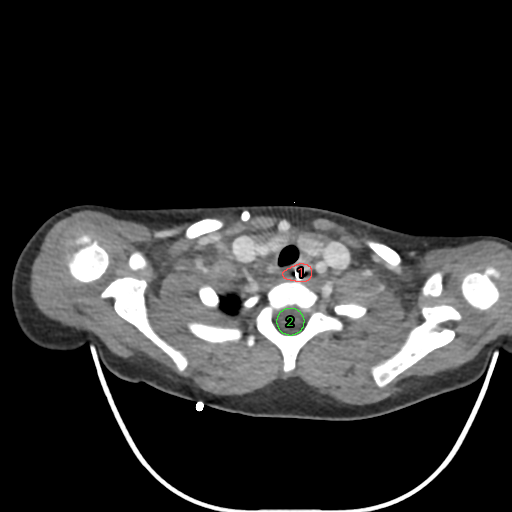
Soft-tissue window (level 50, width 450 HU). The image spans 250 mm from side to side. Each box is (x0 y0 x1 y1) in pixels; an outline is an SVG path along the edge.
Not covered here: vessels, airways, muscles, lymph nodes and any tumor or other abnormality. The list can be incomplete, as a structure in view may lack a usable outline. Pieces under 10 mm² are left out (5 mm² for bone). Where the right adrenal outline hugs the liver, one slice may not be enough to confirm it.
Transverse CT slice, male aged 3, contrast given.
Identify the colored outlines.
1: esophagus
2: spinal canal
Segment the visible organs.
| Organ or tissue | Where |
|---|---|
| Right lung | (221 296 238 313) |
| Spinal canal | outline M285 308L297 309L300 311L304 319L303 327L301 330L292 335L282 333L279 330L276 323V319L279 312Z |
| Esophagus | outline M299 263L307 264L310 266L311 276L308 280L295 281L283 277L282 272L284 270Z |
| Bones | outline M92 244H97L105 252L107 255V266L101 275L97 278L90 281H81L72 274L70 270V263L79 251Z; outline M121 278H134L142 280L145 283L143 301L147 322L152 331L163 342L182 355L186 362L183 368H180L165 351L137 327L116 312L114 307L115 299L112 296L103 295V292L110 284Z; (130 254 144 269); (187 220 220 237); outline M193 324H202L217 328L232 329L236 330L239 333V335L236 339H229L225 341H208L199 337L192 331L191 326Z; (200 287 217 305); (246 298 256 306); (248 336 253 345); outline M294 281L301 283L312 292L315 300L308 307L288 304L273 309L271 321L277 331L285 336L297 335L306 327L310 318L318 312L338 321L340 327L321 331L312 336L298 350L294 366L286 370L281 350L259 330L257 318L261 311L270 305V291L280 284Z; (336 304 364 317); (371 243 399 265); outline M435 306H449L459 315L456 319H447L435 326L437 331L450 330L453 333V338L445 345L428 352L387 383L383 385L378 384L374 378L373 370L391 359L401 350L411 332L425 321L423 310Z; (424 274 441 295); outline M489 269H492L495 272L489 276V279L496 288L498 296L490 306L485 309H482L476 307L467 300L462 291V284L464 279L468 275L483 274Z |
| Skin surface | outline M76 206H305L411 234L505 238L511 243L510 349L503 343L496 345L479 377L470 385L365 419L330 421L258 417L193 403L154 387L125 380L108 370L101 354L87 343L77 349H51L39 345L22 330L12 303L16 263L28 241L47 220Z |